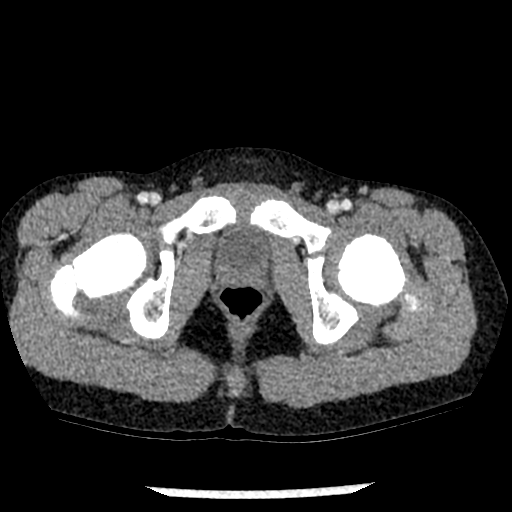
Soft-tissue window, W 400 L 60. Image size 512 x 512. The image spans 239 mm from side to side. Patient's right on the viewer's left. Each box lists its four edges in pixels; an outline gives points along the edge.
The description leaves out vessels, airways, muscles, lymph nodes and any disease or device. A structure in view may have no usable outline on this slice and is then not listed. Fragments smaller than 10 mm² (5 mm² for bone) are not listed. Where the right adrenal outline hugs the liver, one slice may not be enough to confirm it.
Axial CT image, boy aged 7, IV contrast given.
Anatomy:
| Organ or tissue | Where |
|---|---|
| Right proximal femur | outline (115, 233) (132, 234) (141, 243) (145, 252) (142, 271) (129, 285) (118, 291) (91, 298) (79, 290) (71, 300) (75, 315) (62, 315) (50, 295) (49, 285) (54, 274) (61, 267) (70, 264) (73, 258) |
| Urinary bladder | outline (233, 225) (249, 226) (258, 230) (265, 237) (267, 279) (263, 281) (244, 281) (221, 278) (215, 275) (214, 262) (218, 236) (225, 228) |
| Rectum | outline (229, 282) (256, 284) (265, 293) (265, 302) (263, 306) (251, 319) (243, 324) (236, 323) (230, 318) (218, 301) (218, 286) |
| Left proximal femur | outline (362, 234) (372, 234) (385, 239) (392, 247) (403, 270) (404, 282) (399, 294) (386, 303) (368, 304) (355, 300) (348, 295) (338, 281) (338, 265) (344, 248) (350, 241) |
| Other bones | outline (164, 250) (172, 253) (174, 266) (168, 326) (166, 331) (159, 337) (145, 337) (133, 328) (130, 322) (127, 303) (133, 293) (146, 281) (159, 277) (162, 270) (160, 254); outline (209, 196) (219, 196) (226, 199) (235, 211) (235, 219) (218, 229) (206, 233) (197, 233) (183, 227) (176, 233) (172, 241) (166, 241) (162, 233) (162, 228) (169, 222) (184, 214) (197, 201); outline (267, 200) (285, 202) (305, 219) (327, 228) (329, 233) (323, 246) (319, 250) (311, 252) (308, 250) (305, 241) (301, 237) (284, 237) (253, 223) (250, 219) (252, 212) (257, 206); outline (317, 257) (323, 259) (321, 276) (324, 288) (329, 293) (337, 295) (351, 305) (357, 313) (356, 321) (341, 337) (331, 343) (318, 342) (312, 332) (314, 315) (308, 286) (308, 261); left=407, top=296, right=416, bottom=307 |
| Outer skin contour | outline (234, 147) (281, 150) (344, 176) (428, 192) (446, 200) (465, 215) (495, 263) (507, 292) (507, 305) (487, 362) (464, 396) (427, 411) (375, 425) (297, 437) (238, 430) (193, 433) (139, 431) (74, 417) (57, 410) (47, 401) (26, 367) (1, 302) (1, 218) (31, 189) (58, 176) (112, 170) (145, 172) (204, 150) |